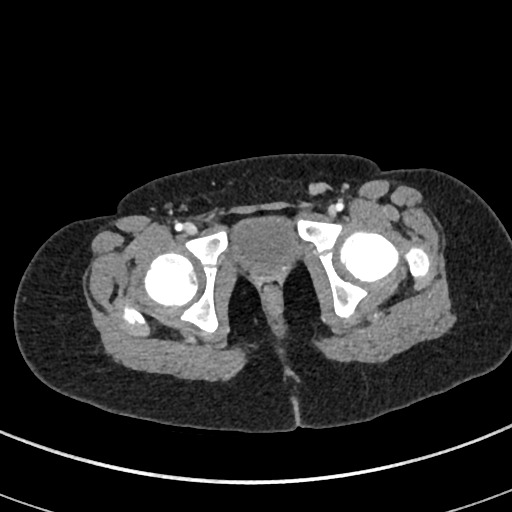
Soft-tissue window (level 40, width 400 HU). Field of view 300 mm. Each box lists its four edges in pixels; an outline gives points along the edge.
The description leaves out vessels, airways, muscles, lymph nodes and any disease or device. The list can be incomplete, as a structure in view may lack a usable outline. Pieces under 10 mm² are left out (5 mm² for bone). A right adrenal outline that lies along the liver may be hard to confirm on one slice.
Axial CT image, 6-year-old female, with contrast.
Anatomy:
Head of the right femur: left=122, top=303, right=144, bottom=324; left=145, top=253, right=197, bottom=306
Bladder: outline (276, 215) (287, 218) (293, 225) (297, 244) (295, 256) (287, 265) (277, 271) (267, 274) (256, 273) (241, 265) (232, 254) (230, 243) (232, 227) (237, 222) (248, 218)
Rectum: left=263, top=283, right=280, bottom=320
Upper left femur: left=339, top=231, right=398, bottom=281; left=404, top=246, right=429, bottom=276
Remaining bones: outline (205, 266) (210, 268) (214, 267) (216, 269) (213, 283) (213, 306) (218, 324) (212, 332) (207, 332) (194, 323) (187, 320) (183, 320) (181, 318) (183, 313) (197, 302) (205, 291); left=186, top=231, right=227, bottom=264; left=298, top=220, right=341, bottom=252; outline (330, 252) (332, 256) (331, 264) (339, 278) (345, 282) (349, 282) (352, 285) (361, 288) (366, 292) (366, 294) (356, 304) (352, 313) (347, 317) (339, 316) (335, 312) (330, 281) (320, 259) (321, 255) (324, 256)
Body surface (skin): outline (309, 152) (360, 156) (385, 168) (438, 170) (467, 185) (492, 209) (510, 231) (511, 237) (509, 358) (488, 373) (445, 393) (365, 423) (338, 429) (296, 429) (278, 435) (173, 427) (107, 413) (58, 393) (29, 368) (16, 341) (14, 302) (29, 262) (56, 231) (72, 222) (106, 214) (130, 192) (162, 176) (241, 158)